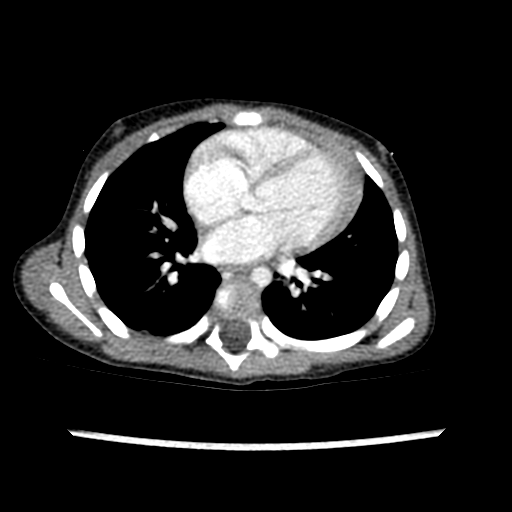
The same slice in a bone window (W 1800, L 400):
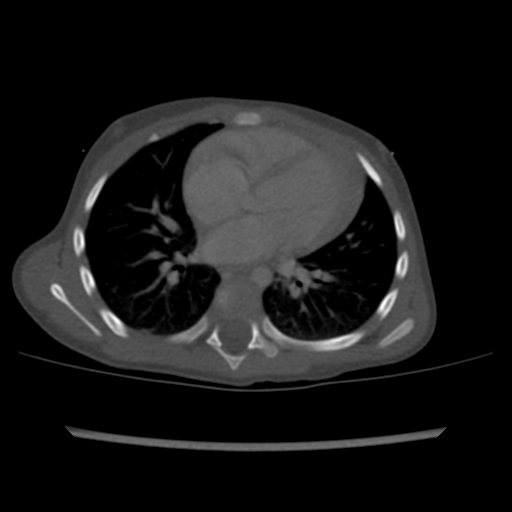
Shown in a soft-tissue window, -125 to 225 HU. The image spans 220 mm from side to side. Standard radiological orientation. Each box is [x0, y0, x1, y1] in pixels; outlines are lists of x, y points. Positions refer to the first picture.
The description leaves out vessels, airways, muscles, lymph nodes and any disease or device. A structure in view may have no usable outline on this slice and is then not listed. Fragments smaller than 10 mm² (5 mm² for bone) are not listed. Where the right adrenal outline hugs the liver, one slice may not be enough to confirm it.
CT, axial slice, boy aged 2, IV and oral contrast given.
On this slice:
Right lung: outline 195,123 220,125 218,130 195,146 183,171 182,196 195,230 196,244 187,255 176,252 164,260 159,270 173,285 178,281 179,265 205,264 216,270 220,281 209,307 197,321 181,331 157,334 127,325 102,299 86,256 85,230 104,184 128,158 143,146 with a hole 160,214 170,218 177,229 172,231 165,227 159,219
Heart: outline 260,126 287,131 337,162 348,180 345,207 335,229 320,245 260,264 212,263 202,252 198,227 186,202 184,184 188,163 195,148 205,139 227,130
Spinal canal: [222, 319, 249, 346]
Esophagus: [231, 266, 250, 282]
Left lung: outline 368,180 381,192 393,221 397,253 388,289 370,316 350,331 322,336 282,330 264,309 262,296 265,290 270,286 279,287 299,302 302,312 308,310 304,302 308,290 319,289 323,283 333,282 336,278 319,267 309,269 299,260 335,239 348,227 364,199
Bones: outline 53,282 56,282 62,287 68,300 72,305 99,330 101,335 97,336 65,304 56,299 52,295 49,287; [72, 226, 84, 256]; [79, 265, 95, 296]; [84, 173, 107, 211]; [99, 308, 128, 337]; [149, 134, 157, 141]; [170, 317, 207, 342]; outline 216,326 218,328 217,333 221,342 221,348 226,353 233,356 246,354 246,356 234,370 230,367 225,359 211,345 206,342 206,340; [218, 290, 229, 306]; [234, 112, 261, 125]; [247, 321, 277, 357]; outline 265,317 282,334 289,338 300,341 326,340 358,331 364,331 364,334 359,340 352,345 343,349 329,352 308,350 291,344 286,344 282,346 264,332 262,328 262,320; outline 357,152 360,153 379,174 382,181 381,186 366,172 356,155; [377, 288, 398, 320]; [378, 318, 413, 347]; [394, 210, 406, 240]; [396, 251, 409, 279]
Skin surface: outline 201,98 261,100 308,108 363,130 387,149 403,176 411,199 433,291 433,326 418,350 393,363 322,379 232,385 101,363 58,341 29,314 15,289 16,265 24,252 61,217 80,168 96,141 112,124 129,114 160,104